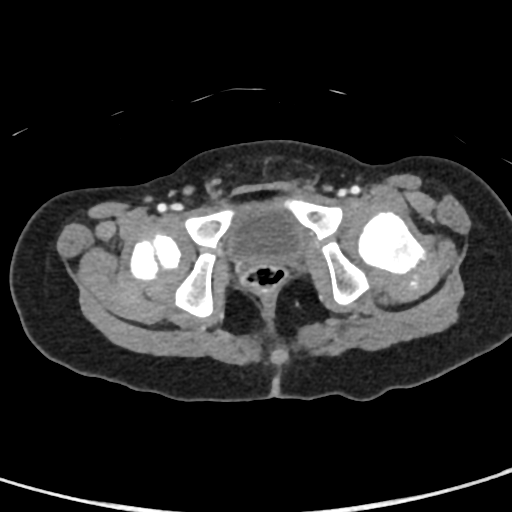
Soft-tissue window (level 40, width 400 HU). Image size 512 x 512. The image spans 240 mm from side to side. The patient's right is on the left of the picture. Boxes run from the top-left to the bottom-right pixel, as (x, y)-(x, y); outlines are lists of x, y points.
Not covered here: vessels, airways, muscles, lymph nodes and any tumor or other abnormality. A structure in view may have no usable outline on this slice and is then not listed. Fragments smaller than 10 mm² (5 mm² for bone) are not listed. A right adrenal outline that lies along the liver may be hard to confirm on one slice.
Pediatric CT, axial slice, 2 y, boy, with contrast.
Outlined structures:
Right femoral head: (129, 234)-(181, 280); 4.0 cm²
Urinary bladder: outline (259, 207) (283, 208) (290, 214) (300, 234) (301, 254) (299, 256) (267, 258) (251, 254) (234, 255) (231, 253) (232, 239) (238, 220) (245, 211); 6.7 cm²
Rectum: (239, 265)-(288, 295); 2.6 cm²
Left femoral head: outline (383, 211) (391, 211) (400, 215) (407, 228) (427, 252) (425, 260) (402, 275) (372, 267) (364, 263) (358, 253) (357, 242) (360, 232) (374, 216); 6.8 cm²
Other bones: (176, 254)-(214, 316); (186, 211)-(231, 247); outline (292, 201) (300, 201) (329, 208) (337, 208) (341, 212) (340, 221) (332, 233) (325, 237) (319, 238) (312, 229) (304, 225) (297, 218) (288, 206) (289, 202); outline (332, 242) (337, 245) (343, 256) (363, 273) (367, 281) (366, 289) (348, 303) (339, 303) (334, 297) (330, 270) (323, 251) (323, 248)
Skin surface: outline (256, 140) (306, 142) (367, 162) (435, 156) (456, 162) (476, 174) (510, 206) (510, 341) (434, 379) (370, 399) (327, 396) (316, 399) (183, 401) (73, 371) (47, 357) (29, 339) (12, 299) (10, 264) (22, 230) (40, 206) (72, 190) (145, 182) (208, 150)